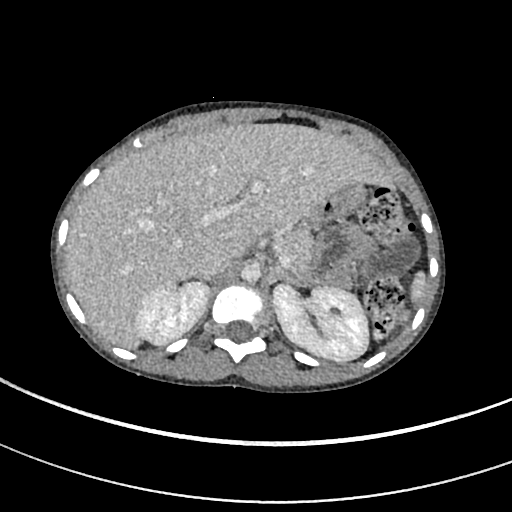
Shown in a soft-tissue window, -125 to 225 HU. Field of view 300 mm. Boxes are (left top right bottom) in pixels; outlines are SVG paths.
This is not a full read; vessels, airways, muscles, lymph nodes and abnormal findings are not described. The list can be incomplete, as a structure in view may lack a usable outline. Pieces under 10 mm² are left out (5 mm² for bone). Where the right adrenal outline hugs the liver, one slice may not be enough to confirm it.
Axial CT image, 9 y, girl, with contrast.
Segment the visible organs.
- Liver: outline M246 123L307 126L355 140L384 161L393 182L350 181L304 212L270 229L238 259L217 273L162 283L142 292L134 301L132 314L137 346L129 349L109 342L91 326L67 279L65 248L78 202L106 170L138 150L183 132Z
- Right kidney: outline M193 280L204 282L209 288L210 297L205 312L192 329L165 345H152L141 340L135 327L136 305L139 299L161 286L183 284Z
- Spinal canal: (226 320 252 342)
- Left kidney: outline M278 284H287L305 297L314 286H332L352 293L361 304L367 319L369 342L365 352L354 359L337 361L314 355L295 345L282 330L274 310L272 292Z
- Pancreas: (277 225 314 272)
- Small intestine: outline M342 220L358 226L384 249L406 236H416L422 247L421 255L405 275L387 271L367 279L356 288L331 283L305 284L299 275L312 267L318 232L323 227Z
- Stomach: outline M353 183H360L366 189V196L362 203L353 211L340 218L323 225H315L310 219V213L313 209L334 192Z
- Large intestine: (358 185 416 246); (362 274 407 343)
- Spleen: (402 309 410 321); (411 270 425 303)
- Bones: (58 220 68 244); (66 294 84 322); (83 169 99 185); (113 348 135 359); (167 339 186 352); (213 286 261 323); outline M256 337L260 338L263 341L265 345L264 349L258 352L247 353L237 362L226 349L216 345L214 342L216 339L225 338L236 344H241L250 342Z; (295 352 318 365); (364 352 385 367); (412 309 424 328); (422 214 432 232); (430 258 437 276)
- Skin surface: outline M219 100L298 104L354 116L386 134L415 170L441 231L445 257L443 293L433 321L421 339L400 360L375 377L357 385L320 393H264L236 387L174 385L148 379L114 365L97 353L67 318L52 276L50 241L58 210L74 182L98 156L149 120L176 108Z